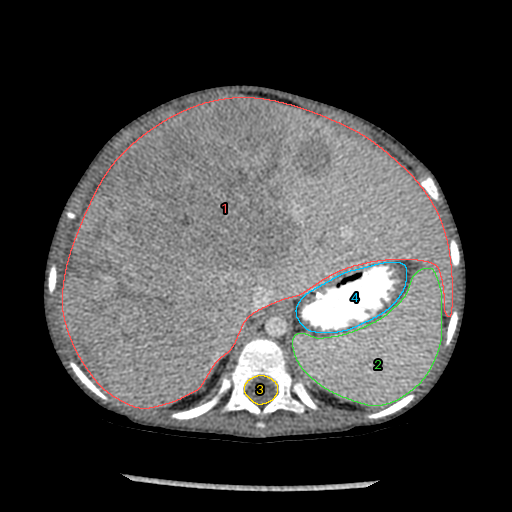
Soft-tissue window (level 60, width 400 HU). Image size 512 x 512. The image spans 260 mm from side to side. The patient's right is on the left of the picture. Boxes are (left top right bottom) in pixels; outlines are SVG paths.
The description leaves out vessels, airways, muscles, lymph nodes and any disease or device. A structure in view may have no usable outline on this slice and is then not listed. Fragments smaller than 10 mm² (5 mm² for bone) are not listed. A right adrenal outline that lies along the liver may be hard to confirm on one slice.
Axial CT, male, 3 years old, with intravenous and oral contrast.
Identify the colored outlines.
1: liver
2: spleen
3: vertebral canal
4: stomach
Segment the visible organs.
- Vertebral canal: (244 375 277 404)
- Liver: outline M232 97L275 100L325 116L364 135L403 166L431 200L445 232L452 276L451 314L447 316L444 311L442 280L434 264L416 259H386L354 265L330 275L299 295L272 303L250 315L231 349L214 364L197 390L162 405L134 407L112 396L96 382L72 344L62 311L63 280L70 250L102 178L133 142L183 110Z; area 187.5 cm²
- Spleen: outline M422 268H432L439 283L441 340L429 371L412 390L390 403L367 405L329 391L301 368L292 347L295 334L305 333L317 338L337 336L374 322L401 300L412 276Z; area 29.0 cm²
- Stomach: outline M383 262H400L406 267L403 291L384 312L355 327L337 332L310 331L299 322L295 310L306 293L344 272Z; area 13.6 cm²
- Bone: (49 268 56 291); outline M72 363L75 364L81 372L98 389L105 397L104 398L95 393L80 379L71 366Z; (174 403 213 419); outline M257 339L274 342L281 351L284 371L291 379L288 389L289 395L303 407L301 412L283 408L270 412L264 410L279 393L278 383L265 373H258L249 377L243 385V394L259 409L257 413L245 408L226 409L235 388L232 374L239 364L241 353L247 344Z; (294 384 315 408); outline M409 395H411L412 398L404 406L392 413L375 418L370 417L372 414H375L388 408Z; (421 178 437 199); (446 313 457 343); (450 241 459 264)
- Body surface (skin): outline M234 85L289 92L367 120L412 152L432 173L445 196L461 242L465 267L461 325L449 361L436 383L417 404L389 421L335 433L267 438L151 427L126 419L92 400L68 374L54 349L44 312L45 267L62 210L88 165L113 135L147 111L185 94Z